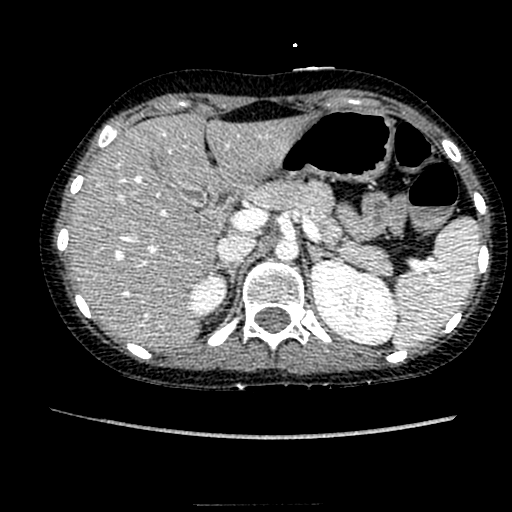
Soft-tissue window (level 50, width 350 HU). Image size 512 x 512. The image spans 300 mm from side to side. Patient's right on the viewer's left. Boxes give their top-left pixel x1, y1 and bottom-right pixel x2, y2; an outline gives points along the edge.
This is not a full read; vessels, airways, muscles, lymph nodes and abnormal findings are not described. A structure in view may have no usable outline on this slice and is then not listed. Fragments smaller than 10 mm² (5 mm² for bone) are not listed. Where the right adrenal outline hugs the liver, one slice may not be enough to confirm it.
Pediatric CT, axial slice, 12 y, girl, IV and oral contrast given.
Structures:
Liver: outline [313, 111, 320, 113, 268, 164, 259, 182, 231, 211, 216, 244, 215, 265, 189, 287, 185, 297, 186, 308, 190, 316, 200, 323, 194, 341, 172, 353, 149, 351, 113, 330, 97, 315, 72, 270, 68, 240, 74, 207, 84, 182, 97, 159, 118, 136, 140, 122, 166, 115, 195, 114, 222, 122, 249, 123] with a hole [173, 180, 202, 189, 208, 197, 205, 205, 197, 208, 185, 202, 171, 183]; 111.0 cm²
Gallbladder: outline [173, 181, 202, 190, 207, 197, 204, 205, 197, 207, 185, 201, 180, 196, 178, 190, 172, 183]; 1.7 cm²
Right kidney: x1=188 y1=276 x2=226 y2=316; 4.0 cm²
Pancreas: outline [277, 179, 314, 180, 329, 185, 333, 193, 331, 215, 340, 230, 355, 244, 382, 248, 391, 264, 391, 274, 385, 275, 364, 269, 334, 253, 323, 242, 318, 226, 305, 213, 292, 208, 268, 209, 248, 197, 248, 194, 259, 186]; 15.0 cm²
Spinal canal: x1=256 y1=308 x2=289 y2=331
Stomach: outline [335, 110, 382, 113, 392, 120, 389, 160, 377, 178, 354, 182, 315, 175, 273, 177, 267, 172, 269, 166, 306, 128]; 22.8 cm²
Left adrenal gland: outline [307, 243, 311, 243, 337, 258, 333, 259, 329, 257, 322, 257, 320, 260, 313, 260, 308, 253]; 1.0 cm²
Left kidney: outline [323, 261, 336, 261, 381, 279, 391, 294, 396, 310, 395, 327, 387, 340, 378, 345, 359, 343, 336, 333, 327, 325, 314, 300, 311, 279, 312, 267]; 18.3 cm²
Small intestine: outline [370, 190, 384, 192, 390, 197, 400, 192, 405, 194, 407, 211, 403, 229, 399, 235, 395, 236, 386, 231, 372, 239, 359, 241, 349, 235, 336, 216, 335, 206, 342, 201, 350, 202, 360, 214, 362, 212, 361, 197]; 9.2 cm²
Spleen: outline [461, 215, 475, 221, 479, 235, 478, 260, 467, 296, 435, 335, 411, 349, 398, 349, 392, 343, 399, 320, 396, 283, 403, 274, 434, 256, 437, 235]; 23.4 cm²
Large intestine: outline [400, 120, 419, 130, 440, 156, 454, 168, 458, 178, 459, 196, 455, 207, 441, 226, 424, 235, 415, 233, 410, 220, 408, 188, 413, 177, 399, 169, 394, 156, 393, 135]; 16.1 cm²
Bones: x1=58 y1=230 x2=67 y2=248; x1=71 y1=177 x2=82 y2=192; x1=76 y1=297 x2=89 y2=315; x1=99 y1=127 x2=114 y2=145; x1=129 y1=345 x2=148 y2=357; x1=210 y1=323 x2=234 y2=345; outline [267, 262, 285, 264, 296, 271, 303, 286, 303, 307, 313, 313, 328, 336, 327, 340, 310, 334, 305, 341, 288, 337, 273, 346, 260, 337, 247, 337, 244, 334, 246, 322, 244, 284, 258, 265] with a hole [271, 305, 282, 307, 290, 316, 288, 325, 274, 334, 262, 329, 254, 320, 254, 315, 259, 310]; x1=389 y1=352 x2=405 y2=361; x1=443 y1=141 x2=459 y2=160; x1=446 y1=314 x2=459 y2=330; x1=474 y1=194 x2=485 y2=211; x1=478 y1=248 x2=487 y2=270
Skin surface: outline [190, 68, 250, 75, 335, 68, 368, 72, 392, 80, 416, 94, 465, 141, 485, 167, 503, 203, 510, 224, 510, 262, 491, 314, 464, 351, 430, 373, 373, 385, 272, 384, 231, 391, 202, 391, 166, 387, 125, 377, 99, 361, 80, 343, 56, 310, 42, 270, 38, 237, 48, 193, 72, 151, 119, 96, 153, 76]